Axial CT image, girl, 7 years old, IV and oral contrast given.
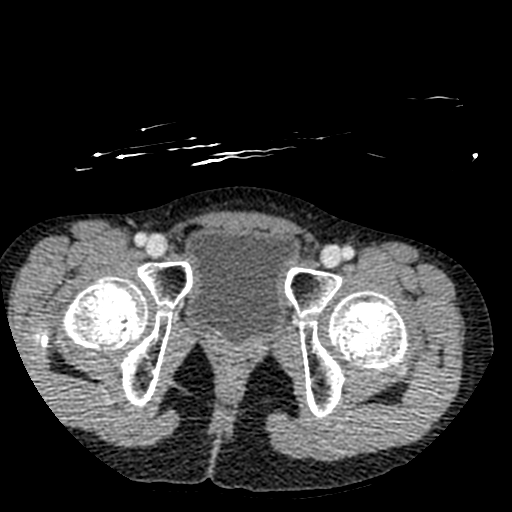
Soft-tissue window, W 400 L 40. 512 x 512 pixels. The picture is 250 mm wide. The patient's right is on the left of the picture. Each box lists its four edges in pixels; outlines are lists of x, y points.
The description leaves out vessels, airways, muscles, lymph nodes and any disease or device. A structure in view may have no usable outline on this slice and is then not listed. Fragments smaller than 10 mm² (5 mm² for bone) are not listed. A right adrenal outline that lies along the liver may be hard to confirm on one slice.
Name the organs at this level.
Right proximal femur, urinary bladder and left proximal femur.
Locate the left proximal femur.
Outline (359, 292) (372, 292) (384, 296) (392, 302) (401, 317) (406, 334) (405, 353) (400, 360) (391, 365) (369, 367) (352, 361) (339, 352) (331, 335) (330, 325) (335, 310) (345, 298).
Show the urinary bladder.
Outline (211, 231) (279, 236) (297, 243) (297, 251) (281, 276) (285, 318) (276, 332) (259, 337) (230, 337) (205, 331) (190, 320) (195, 270) (189, 245) (193, 237).
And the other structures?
Right proximal femur: outline (105, 277) (118, 277) (133, 283) (142, 294) (147, 307) (141, 331) (117, 349) (101, 349) (81, 344) (70, 336) (65, 326) (67, 313) (74, 300)
Other bones: outline (159, 311) (171, 312) (170, 330) (155, 389) (150, 398) (140, 406) (132, 403) (125, 394) (126, 392) (122, 384) (123, 373) (121, 364) (124, 358) (128, 356) (128, 353) (151, 334); left=137, top=261, right=192, bottom=308; left=285, top=267, right=341, bottom=317; outline (309, 320) (317, 323) (317, 338) (321, 346) (339, 366) (344, 378) (338, 402) (329, 413) (321, 417) (312, 412) (306, 397) (306, 373) (301, 349) (301, 329) (298, 322)
Skin surface: outline (227, 186) (254, 186) (290, 194) (340, 218) (422, 242) (451, 257) (475, 282) (485, 302) (492, 331) (492, 345) (485, 367) (452, 419) (425, 447) (401, 465) (359, 483) (297, 492) (254, 492) (207, 483) (140, 481) (112, 467) (85, 446) (63, 424) (38, 390) (20, 355) (1, 300) (1, 250) (28, 228) (51, 218) (135, 211) (194, 192)